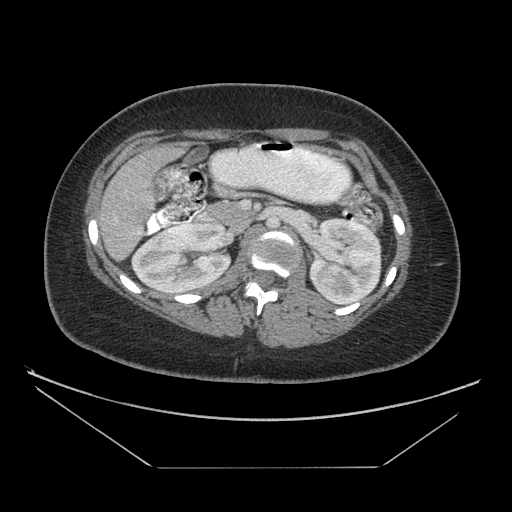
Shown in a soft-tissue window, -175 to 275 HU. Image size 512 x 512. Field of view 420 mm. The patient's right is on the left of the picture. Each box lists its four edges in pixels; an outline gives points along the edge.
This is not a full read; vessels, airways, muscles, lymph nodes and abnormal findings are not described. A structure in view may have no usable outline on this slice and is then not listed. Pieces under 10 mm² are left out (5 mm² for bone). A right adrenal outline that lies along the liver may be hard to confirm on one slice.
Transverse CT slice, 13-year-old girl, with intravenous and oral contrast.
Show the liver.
Outline (159, 147) (188, 149) (164, 163) (155, 172) (152, 180) (154, 206) (145, 220) (142, 235) (133, 249) (124, 258) (116, 261) (106, 251) (100, 232) (99, 210) (102, 196) (112, 177) (128, 160) (140, 152).
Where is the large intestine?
Outline (180, 163) (200, 168) (205, 172) (207, 204) (191, 221) (173, 223) (145, 235) (145, 225) (153, 211) (166, 204) (165, 201) (156, 199) (154, 192) (155, 178) (165, 167); outline (358, 182) (361, 182) (363, 184) (378, 205) (383, 215) (383, 222) (380, 227) (375, 231) (361, 222) (344, 216) (341, 212) (340, 202) (348, 194) (351, 188).
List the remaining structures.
- Spinal canal: left=257, top=271, right=275, bottom=286
- Gallbladder: left=185, top=145, right=208, bottom=162
- Stomach: outline (270, 140) (294, 142) (345, 160) (352, 174) (345, 195) (328, 205) (304, 203) (264, 189) (230, 187) (210, 177) (208, 159) (214, 152)
- Pancreas: left=211, top=201, right=253, bottom=224
- Duodenum: outline (207, 207) (209, 207) (209, 212) (215, 221) (196, 219) (197, 215)
- Small intestine: outline (213, 183) (239, 192) (260, 192) (289, 202) (292, 205) (283, 205) (256, 196) (236, 198) (220, 197) (214, 194) (212, 186)
- Right kidney: outline (189, 223) (213, 224) (225, 229) (230, 259) (226, 269) (209, 283) (182, 292) (167, 293) (143, 283) (132, 265) (135, 252) (160, 232)
- Left kidney: outline (335, 218) (363, 225) (375, 235) (380, 247) (380, 268) (375, 285) (365, 296) (351, 303) (336, 303) (325, 297) (314, 285) (308, 269) (310, 252) (321, 224)
- Bones: left=88, top=220, right=98, bottom=243; outline (121, 275) (125, 276) (133, 282) (140, 289) (140, 291) (136, 293) (128, 289) (122, 283) (120, 279); left=175, top=293, right=200, bottom=304; outline (252, 282) (255, 282) (265, 292) (277, 292) (277, 298) (273, 301) (267, 301) (262, 306) (261, 311) (259, 313) (257, 313) (257, 298) (255, 296) (250, 296) (246, 294) (247, 286); outline (254, 255) (257, 257) (257, 259) (262, 262) (274, 263) (278, 265) (286, 270) (288, 275) (283, 276) (272, 269) (267, 270) (255, 267) (252, 262) (252, 256); outline (271, 231) (278, 234) (287, 234) (291, 238) (293, 243) (291, 244) (285, 240) (276, 238) (261, 238) (265, 233); outline (356, 302) (359, 305) (347, 314) (339, 315) (335, 312) (338, 308) (344, 308); left=385, top=267, right=395, bottom=285; left=393, top=215, right=404, bottom=234
- Skin surface: outline (220, 82) (291, 84) (341, 94) (374, 110) (409, 145) (445, 201) (459, 247) (457, 304) (447, 329) (428, 351) (402, 367) (383, 373) (309, 385) (272, 383) (257, 386) (146, 373) (85, 349) (62, 332) (46, 296) (44, 233) (54, 191) (71, 158) (101, 124) (125, 107) (167, 90)